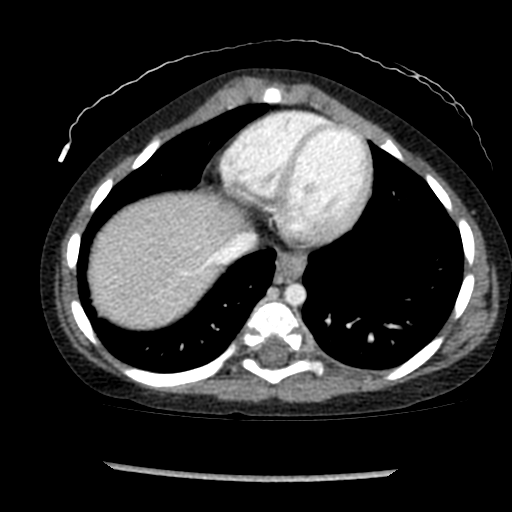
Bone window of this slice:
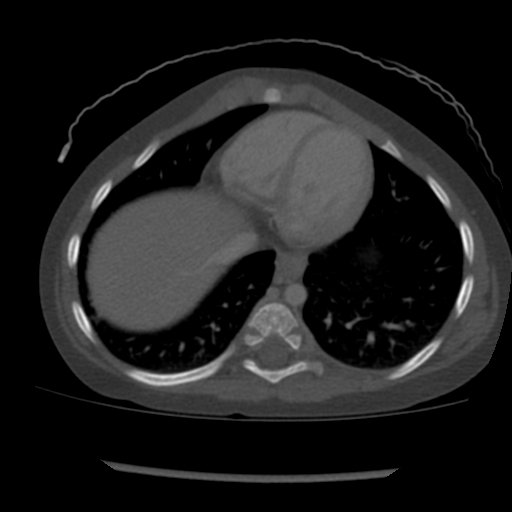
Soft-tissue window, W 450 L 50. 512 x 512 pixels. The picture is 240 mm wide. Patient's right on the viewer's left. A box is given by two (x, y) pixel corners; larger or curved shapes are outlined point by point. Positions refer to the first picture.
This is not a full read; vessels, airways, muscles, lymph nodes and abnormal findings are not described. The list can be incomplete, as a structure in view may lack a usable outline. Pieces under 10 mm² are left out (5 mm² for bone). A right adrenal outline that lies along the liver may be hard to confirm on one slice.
Axial CT, boy, 4 years old, with intravenous and oral contrast.
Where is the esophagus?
At (273, 253)-(304, 283).
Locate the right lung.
Outline (256, 104) (265, 105) (265, 110) (242, 125) (211, 154) (195, 184) (167, 187) (139, 195) (112, 211) (95, 229) (87, 244) (82, 274) (87, 289) (86, 298) (92, 309) (88, 311) (81, 292) (81, 247) (92, 218) (112, 190) (175, 138) (227, 112); outline (263, 251) (274, 254) (271, 280) (224, 349) (208, 361) (186, 367) (149, 369) (121, 359) (100, 338) (97, 326) (102, 321) (116, 330) (134, 335) (169, 330) (191, 315) (234, 265) with a hole (211, 321) (220, 327) (214, 333) (213, 342) (208, 325).
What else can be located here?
- Liver: outline (177, 189) (209, 191) (238, 204) (253, 222) (258, 246) (231, 261) (197, 301) (171, 324) (134, 330) (109, 323) (96, 310) (88, 284) (88, 259) (96, 235) (114, 214) (128, 204)
- Heart: outline (282, 110) (312, 112) (335, 121) (359, 133) (369, 148) (371, 184) (365, 205) (340, 238) (323, 249) (298, 247) (285, 240) (221, 176) (222, 159) (231, 141) (253, 122)
- Spinal canal: (260, 341)-(288, 366)
- Left lung: outline (371, 144) (401, 162) (427, 184) (457, 228) (463, 254) (461, 283) (442, 326) (406, 360) (383, 368) (350, 365) (331, 356) (321, 348) (302, 318) (302, 308) (308, 296) (302, 279) (309, 258) (349, 234) (372, 196) (374, 166)
- Bones: (66, 233)-(79, 267); (71, 301)-(95, 342); (90, 179)-(112, 210); outline (232, 346) (233, 351) (221, 363) (221, 365) (214, 373) (193, 382) (174, 386) (152, 386) (130, 377) (125, 372) (126, 370) (133, 369) (156, 374) (173, 374) (186, 372) (209, 364) (220, 357); (132, 141)-(158, 168); outline (247, 359) (254, 361) (257, 366) (261, 369) (279, 370) (286, 368) (299, 361) (306, 361) (310, 363) (319, 363) (322, 368) (322, 371) (321, 373) (319, 373) (316, 369) (306, 369) (303, 371) (287, 375) (279, 381) (272, 383) (244, 367) (243, 362); outline (272, 302) (283, 304) (296, 319) (297, 326) (294, 326) (288, 334) (295, 334) (301, 337) (298, 349) (293, 349) (276, 333) (271, 333) (265, 337) (263, 341) (253, 346) (245, 342) (244, 337) (246, 334) (258, 336) (260, 334) (254, 327) (250, 327) (248, 325) (248, 322) (254, 313) (264, 304); (263, 88)-(280, 102); (381, 140)-(401, 158); outline (440, 338) (441, 342) (439, 346) (423, 363) (401, 377) (395, 379) (388, 378) (388, 376) (391, 373) (407, 362) (426, 346) (434, 340); (427, 175)-(451, 209); (455, 275)-(474, 317); (459, 220)-(474, 263)
- Skin surface: outline (243, 68) (305, 70) (355, 90) (425, 135) (477, 187) (510, 241) (510, 301) (490, 355) (464, 383) (433, 399) (386, 413) (270, 421) (240, 415) (206, 417) (177, 414) (113, 398) (89, 387) (63, 358) (50, 334) (42, 308) (40, 263) (46, 235) (64, 198) (92, 161) (139, 122) (199, 84)